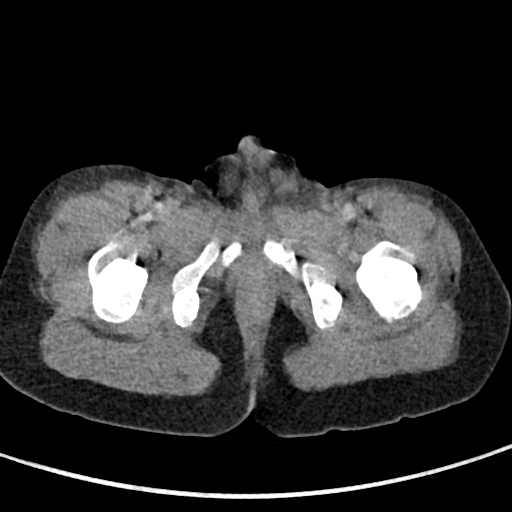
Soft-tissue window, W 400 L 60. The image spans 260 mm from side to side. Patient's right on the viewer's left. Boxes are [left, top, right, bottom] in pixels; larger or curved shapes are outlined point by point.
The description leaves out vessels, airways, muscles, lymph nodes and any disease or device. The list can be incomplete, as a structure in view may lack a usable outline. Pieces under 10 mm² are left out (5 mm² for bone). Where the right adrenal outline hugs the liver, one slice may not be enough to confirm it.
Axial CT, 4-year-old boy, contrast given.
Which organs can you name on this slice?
Upper right femur and upper left femur.
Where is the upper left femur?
Outline 382,240 397,244 401,253 409,258 416,271 421,299 411,315 403,320 394,321 381,316 356,281 356,270 363,254.
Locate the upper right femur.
Outline 107,244 113,244 124,252 136,256 135,263 146,270 148,275 135,312 129,319 120,323 102,318 93,305 92,286 88,274 89,261 95,252.
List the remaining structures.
Remaining bones: outline 212,243 216,247 217,256 197,283 196,293 199,300 197,312 190,323 184,326 180,325 176,322 172,311 174,279 183,268 192,264 204,249; [222, 243, 239, 264]; outline 268,242 275,242 281,245 286,251 291,252 293,254 295,260 295,270 293,272 290,272 281,264 273,261 267,256 264,251 264,247; outline 305,266 308,267 307,270 309,272 314,271 319,277 333,287 341,298 341,306 335,319 330,325 325,327 319,326 314,318 311,299 302,275
Body surface (skin): outline 245,137 261,140 328,182 359,174 407,175 439,187 461,206 510,285 511,296 510,345 477,394 436,413 365,431 274,439 263,435 250,417 239,429 226,435 189,437 89,421 47,407 1,382 1,262 37,194 60,174 91,164 132,164 189,178